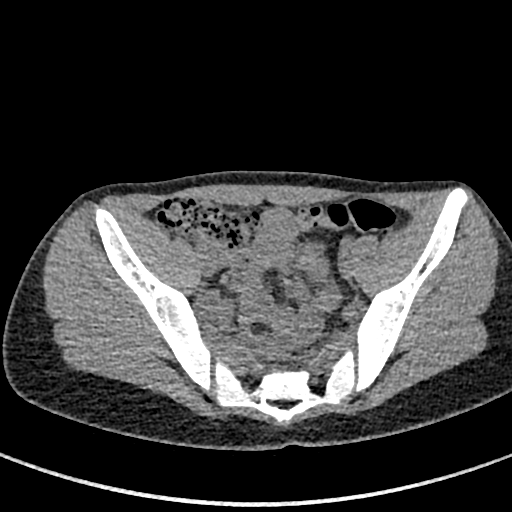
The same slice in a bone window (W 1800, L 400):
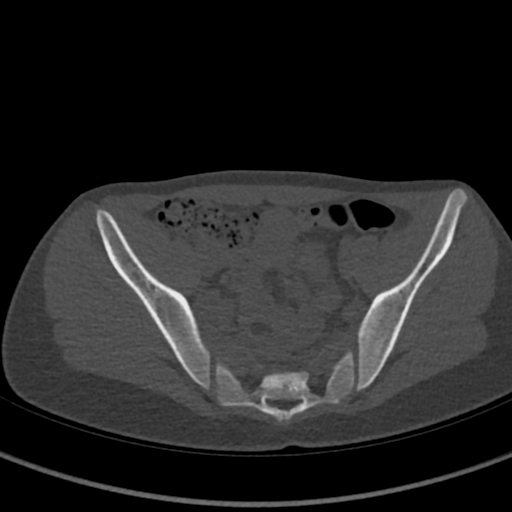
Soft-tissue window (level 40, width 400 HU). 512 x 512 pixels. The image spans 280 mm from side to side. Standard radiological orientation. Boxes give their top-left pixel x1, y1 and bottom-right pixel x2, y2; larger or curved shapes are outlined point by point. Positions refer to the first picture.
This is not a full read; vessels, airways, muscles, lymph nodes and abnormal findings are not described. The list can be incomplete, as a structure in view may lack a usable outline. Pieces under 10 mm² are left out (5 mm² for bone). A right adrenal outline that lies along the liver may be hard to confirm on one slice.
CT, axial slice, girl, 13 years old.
On this slice:
Small intestine: outline [271, 207, 288, 208, 293, 213, 297, 234, 290, 246, 291, 261, 313, 285, 312, 300, 319, 311, 322, 330, 302, 350, 271, 348, 256, 362, 239, 354, 223, 339, 210, 314, 207, 296, 210, 286, 228, 268, 237, 268, 244, 261, 260, 232, 262, 213]; about 31.9 cm² on this slice. The large intestine is at outline [177, 195, 221, 204, 250, 206, 259, 212, 260, 221, 256, 235, 239, 263, 219, 268, 204, 243, 172, 233, 155, 221, 154, 214, 161, 202]; outline [355, 197, 372, 198, 389, 205, 397, 214, 397, 222, 392, 229, 380, 234, 321, 227, 318, 230, 342, 296, 342, 306, 334, 312, 327, 312, 316, 305, 317, 288, 294, 259, 294, 244, 300, 235, 297, 211, 306, 203]; about 30.0 cm² on this slice. Rectum: outline [275, 350, 294, 352, 299, 357, 300, 366, 296, 369, 288, 370, 268, 369, 264, 364, 264, 357, 267, 353]; about 2.0 cm² on this slice. Skeleton: outline [98, 209, 111, 214, 145, 268, 187, 300, 199, 336, 209, 352, 207, 389, 194, 381, 183, 368, 145, 306, 112, 265, 96, 223]; outline [349, 351, 353, 360, 353, 385, 338, 403, 324, 401, 295, 413, 287, 420, 279, 421, 255, 407, 222, 405, 218, 399, 217, 391, 220, 388, 216, 380, 218, 363, 231, 372, 245, 393, 257, 389, 267, 375, 306, 372, 308, 375, 306, 385, 309, 392, 320, 398, 325, 397, 333, 367] with a hole [278, 397, 300, 398, 302, 401, 288, 411, 271, 407, 265, 402, 267, 398]; outline [457, 188, 464, 191, 467, 199, 461, 207, 452, 242, 418, 288, 393, 349, 378, 374, 369, 385, 357, 390, 357, 333, 360, 324, 375, 296, 398, 284, 411, 272, 430, 239, 447, 197]. The outer skin contour is at outline [230, 170, 315, 172, 379, 182, 449, 180, 465, 184, 475, 191, 510, 233, 510, 395, 450, 419, 396, 435, 343, 445, 267, 451, 199, 449, 136, 439, 54, 415, 19, 396, 1, 371, 1, 325, 28, 260, 67, 207, 84, 193, 109, 184, 155, 182].